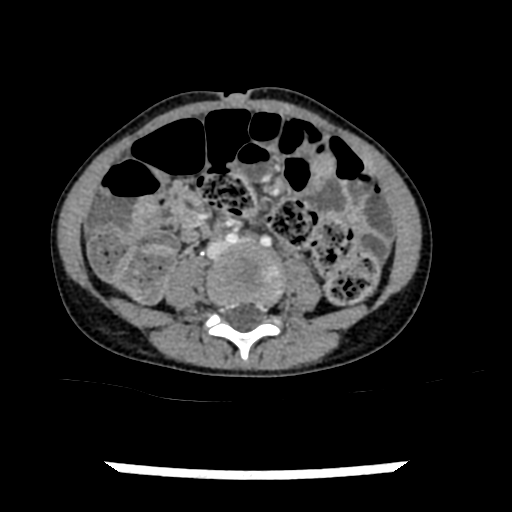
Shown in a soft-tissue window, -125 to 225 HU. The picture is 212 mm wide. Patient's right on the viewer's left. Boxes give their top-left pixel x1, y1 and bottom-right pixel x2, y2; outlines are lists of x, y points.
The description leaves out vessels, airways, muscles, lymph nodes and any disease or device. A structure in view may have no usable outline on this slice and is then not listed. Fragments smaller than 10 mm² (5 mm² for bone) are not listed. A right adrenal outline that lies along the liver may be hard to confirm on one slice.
CT, axial slice, 3 y, female, with intravenous contrast.
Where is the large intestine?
Outline [226, 107, 248, 108, 252, 113, 248, 124, 250, 141, 238, 150, 233, 166, 255, 194, 255, 215, 250, 220, 240, 219, 204, 202, 196, 193, 194, 174, 178, 178, 166, 175, 168, 185, 156, 199, 163, 225, 179, 239, 181, 248, 161, 300, 154, 305, 140, 305, 102, 281, 88, 259, 82, 224, 96, 185, 113, 162, 122, 158, 136, 159, 130, 154, 129, 146, 141, 134, 179, 118, 204, 115, 214, 108]; outline [285, 195, 299, 198, 320, 214, 354, 228, 357, 248, 369, 251, 379, 267, 379, 286, 371, 298, 349, 306, 338, 306, 327, 299, 320, 277, 308, 258, 281, 242, 262, 220, 262, 215].
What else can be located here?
- Small intestine: outline [169, 187, 180, 187, 193, 192, 221, 222, 221, 235, 217, 239, 210, 241, 204, 239, 195, 239, 188, 242, 183, 241, 164, 222, 164, 213, 158, 197]; outline [259, 110, 280, 112, 317, 124, 343, 138, 362, 157, 383, 189, 395, 233, 392, 249, 383, 265, 369, 248, 360, 247, 358, 230, 352, 223, 319, 211, 303, 197, 287, 190, 277, 161, 273, 162, 270, 173, 255, 182, 248, 181, 239, 173, 236, 160, 240, 151, 253, 140, 250, 126]
- Bones: outline [213, 315, 216, 315, 219, 318, 220, 323, 226, 324, 234, 330, 241, 333, 250, 332, 258, 326, 266, 323, 274, 325, 277, 327, 279, 331, 274, 335, 263, 335, 255, 340, 249, 347, 247, 357, 244, 359, 241, 355, 240, 348, 234, 342, 224, 336, 213, 335, 209, 332, 211, 327, 208, 326, 206, 323]
- Skin surface: outline [260, 88, 291, 90, 325, 106, 379, 144, 411, 179, 427, 210, 432, 235, 429, 274, 415, 312, 402, 330, 376, 351, 344, 365, 293, 376, 195, 374, 136, 361, 102, 347, 73, 321, 54, 276, 51, 224, 65, 187, 106, 140, 156, 104, 187, 92, 238, 94]